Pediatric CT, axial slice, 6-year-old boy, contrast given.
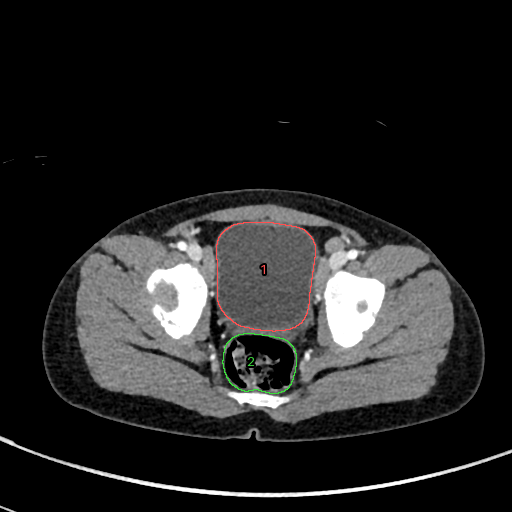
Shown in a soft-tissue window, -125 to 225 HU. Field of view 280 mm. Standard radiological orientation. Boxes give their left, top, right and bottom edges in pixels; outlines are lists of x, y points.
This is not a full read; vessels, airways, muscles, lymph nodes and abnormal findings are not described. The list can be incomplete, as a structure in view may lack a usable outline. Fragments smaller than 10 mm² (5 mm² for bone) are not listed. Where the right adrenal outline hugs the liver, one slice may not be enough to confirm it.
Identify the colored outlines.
1: urinary bladder
2: rectum
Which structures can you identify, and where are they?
- Urinary bladder: outline (243, 222) (296, 226) (313, 239) (315, 257) (308, 309) (302, 322) (295, 327) (272, 331) (240, 326) (228, 318) (218, 304) (217, 240) (225, 229)
- Rectum: outline (243, 333) (283, 338) (293, 346) (296, 353) (296, 366) (293, 379) (287, 389) (278, 393) (257, 389) (244, 391) (229, 382) (222, 363) (224, 348) (232, 337)
- Bones: outline (180, 264) (189, 264) (197, 270) (206, 285) (206, 298) (200, 315) (191, 331) (188, 334) (174, 338) (165, 330) (155, 316) (153, 308) (158, 305) (166, 312) (173, 311) (178, 306) (179, 293) (172, 283) (168, 283) (163, 279) (154, 284) (152, 291) (148, 289) (147, 283) (150, 276) (157, 269) (166, 270); outline (231, 393) (265, 394) (269, 396) (287, 399) (275, 407) (271, 407) (268, 405) (256, 405) (249, 403) (247, 401) (240, 403) (230, 394); outline (340, 271) (358, 277) (376, 279) (384, 287) (379, 309) (372, 314) (373, 323) (361, 333) (361, 339) (349, 347) (340, 345) (333, 338) (328, 324) (324, 296) (328, 281)
- Skin surface: outline (243, 188) (275, 188) (327, 196) (387, 220) (424, 243) (462, 286) (479, 318) (484, 342) (484, 367) (470, 400) (450, 415) (402, 429) (327, 441) (276, 443) (251, 439) (201, 439) (142, 429) (99, 417) (60, 397) (44, 368) (42, 335) (50, 300) (71, 265) (110, 230) (136, 214) (190, 196)